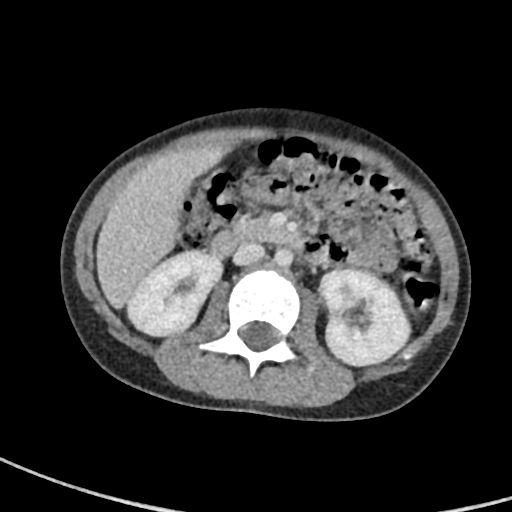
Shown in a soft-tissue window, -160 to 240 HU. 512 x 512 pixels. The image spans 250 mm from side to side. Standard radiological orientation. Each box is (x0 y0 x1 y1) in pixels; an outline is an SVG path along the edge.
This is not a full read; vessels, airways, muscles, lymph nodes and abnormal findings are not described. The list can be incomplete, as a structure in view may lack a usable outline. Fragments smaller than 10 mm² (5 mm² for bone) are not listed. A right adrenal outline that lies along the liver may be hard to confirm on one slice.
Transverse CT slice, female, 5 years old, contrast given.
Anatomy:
Liver: outline M201 147H225L228 150L189 181L177 203L172 247L141 278L124 303L119 308L114 307L104 293L97 268L98 241L110 208L126 183L145 165L171 152Z
Right kidney: outline M194 251L217 259L222 265V272L205 295L191 324L182 331L165 336L153 335L136 327L128 316L127 308L137 286L159 264L179 254Z
Large bowel: outline M220 167L229 168L236 177V192L239 200L238 216L229 227L213 235L204 251L188 249L180 244L177 236L179 203L185 195H192L201 182Z; outline M291 135L305 136L329 150L354 155L362 163V168L351 175L327 171L313 183L294 181L285 172H273L266 169L256 157L255 148L258 142L263 138H283Z; outline M403 258L407 260V268L411 272L425 278H431L437 284V293L433 303L425 315L419 319L413 314L404 293L402 271L400 267V260Z
Duodenum: (210 230 239 258); (266 228 305 248)
Pancreas: (232 217 273 241)
Small bowel: outline M367 171L389 176L409 195L427 229L433 249L426 274L411 270L404 256L399 258L394 272L386 277L357 267L310 263L298 251L308 238L321 234L330 225L319 207L309 204L258 208L248 205L239 193L240 181L248 174H279L292 182L312 185L327 173L348 178Z
Vertebral canal: (243 322 277 349)
Left kidney: outline M339 269L362 270L386 282L395 292L409 320L411 329L406 342L380 361L353 365L338 358L328 346L326 328L330 313L320 292V282L325 274Z
Bone: outline M260 270L273 271L287 280L297 294L299 308L293 325L285 334L269 322L259 319L248 321L236 330L237 336L253 352L265 351L283 341L293 355L283 361L263 360L251 375L250 363L246 357L238 353L230 354L201 348L200 345L219 340L228 333L229 302L235 286L246 275Z
Body surface (skin): outline M255 106L324 112L375 132L423 169L444 196L459 224L471 273L469 306L463 329L435 378L416 397L393 411L366 419L307 421L175 403L112 376L89 354L74 329L62 293L60 255L68 219L89 183L120 153L156 132L198 116Z